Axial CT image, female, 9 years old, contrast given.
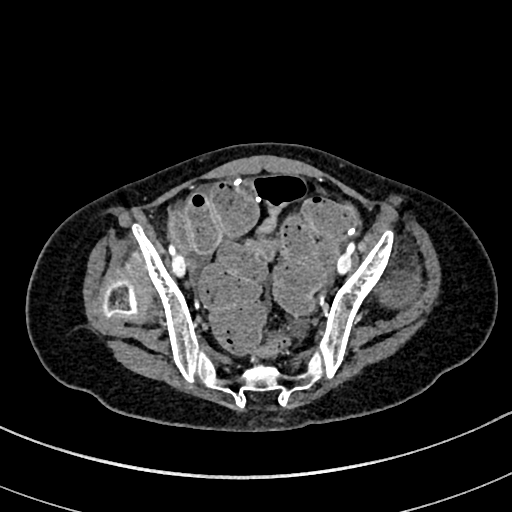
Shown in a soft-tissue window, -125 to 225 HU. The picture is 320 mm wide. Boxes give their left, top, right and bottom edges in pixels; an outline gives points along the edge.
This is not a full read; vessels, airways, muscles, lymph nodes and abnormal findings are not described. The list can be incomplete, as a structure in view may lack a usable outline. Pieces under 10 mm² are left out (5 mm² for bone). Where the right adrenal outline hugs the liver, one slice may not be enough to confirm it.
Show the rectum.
Outline (271, 331) (275, 331) (288, 336) (291, 339) (291, 342) (289, 346) (281, 349) (276, 356) (270, 358) (260, 358) (253, 351) (259, 348) (264, 343) (268, 334).
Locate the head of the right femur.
Outline (122, 280) (130, 282) (134, 288) (137, 313) (116, 313) (111, 318) (108, 318) (104, 313) (102, 306) (104, 294) (110, 285).
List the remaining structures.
- Large bowel: outline (270, 174) (302, 178) (307, 187) (306, 193) (284, 206) (273, 229) (264, 235) (255, 234) (258, 226) (270, 215) (268, 204) (260, 201) (258, 220) (236, 240) (239, 244) (244, 244) (249, 238) (279, 239) (285, 220) (291, 214) (297, 214) (302, 204) (312, 196) (353, 205) (361, 216) (362, 226) (337, 259) (333, 282) (319, 298) (316, 312) (310, 315) (294, 316) (274, 298) (273, 268) (282, 259) (282, 254) (275, 252) (274, 260) (267, 264) (268, 276) (259, 297) (268, 315) (260, 343) (247, 353) (238, 355) (227, 351) (213, 334) (209, 325) (209, 308) (197, 291) (200, 272) (210, 262) (210, 256) (193, 251) (184, 253) (174, 245) (167, 232) (167, 208) (200, 185)
- Remaining bones: outline (134, 224) (141, 228) (185, 300) (197, 341) (192, 381) (185, 378) (174, 360) (164, 307) (149, 276) (146, 261) (132, 230); outline (200, 353) (211, 363) (214, 377) (217, 380) (229, 380) (230, 383) (247, 370) (259, 366) (275, 368) (286, 376) (299, 377) (310, 369) (310, 361) (316, 354) (319, 356) (321, 372) (318, 375) (319, 377) (308, 387) (292, 391) (288, 396) (286, 404) (283, 406) (278, 401) (278, 397) (283, 391) (281, 388) (275, 388) (266, 391) (249, 391) (244, 389) (242, 393) (245, 402) (243, 407) (240, 407) (231, 393) (217, 387) (210, 387) (201, 379) (198, 371); outline (386, 231) (390, 231) (393, 238) (387, 263) (359, 305) (347, 337) (343, 357) (333, 375) (328, 377) (320, 343) (326, 330) (334, 298)
- Body surface (skin): outline (253, 142) (282, 142) (316, 148) (421, 190) (452, 208) (480, 240) (495, 274) (497, 311) (484, 343) (466, 361) (404, 403) (365, 417) (272, 435) (206, 433) (125, 417) (53, 377) (32, 346) (25, 319) (30, 276) (53, 232) (77, 210) (117, 188) (194, 156)